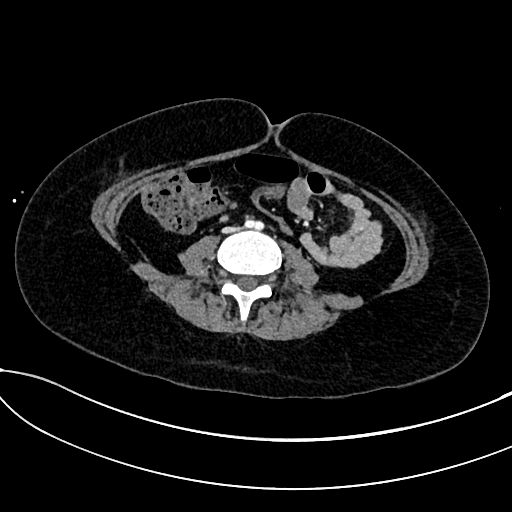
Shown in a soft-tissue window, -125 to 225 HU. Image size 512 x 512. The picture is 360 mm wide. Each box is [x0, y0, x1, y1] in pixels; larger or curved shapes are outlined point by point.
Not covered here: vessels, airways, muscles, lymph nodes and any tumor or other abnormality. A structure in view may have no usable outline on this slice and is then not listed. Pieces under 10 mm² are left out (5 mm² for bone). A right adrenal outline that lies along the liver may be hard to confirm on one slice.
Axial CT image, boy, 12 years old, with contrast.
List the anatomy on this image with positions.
Small bowel: outline 311,171 322,173 338,189 358,197 371,212 369,219 379,220 381,223 382,248 367,263 354,268 325,266 316,261 302,245 299,238 305,232 309,232 316,243 325,245 331,236 340,235 349,226 354,214 351,208 345,207 331,194 312,194 307,198 307,205 314,212 311,220 290,212 286,207 290,185
Large bowel: outline 195,166 209,167 212,171 211,185 217,186 224,196 237,204 232,209 228,208 199,220 195,231 191,234 172,233 166,230 155,216 144,210 141,195 160,180; [219, 214, 228, 222]; outline 247,152 284,156 295,160 298,164 300,172 288,184 282,197 270,199 261,195 258,198 259,204 264,209 285,219 293,235 284,233 280,229 278,222 262,212 251,199 251,194 255,188 269,184 241,175 233,169 235,159
Bone: [218, 231, 281, 274]; outline 226,283 236,285 243,292 250,292 259,286 268,285 271,290 271,294 268,297 256,298 250,304 247,316 245,319 242,319 240,307 236,298 231,294 224,294 221,291 221,289
Body surface (skin): outline 210,98 244,100 275,122 307,112 343,118 393,144 436,182 475,236 489,278 489,302 483,327 473,348 456,367 407,387 381,389 342,399 263,399 225,391 198,391 138,375 69,344 37,319 22,295 14,263 18,227 33,192 62,160 109,130 163,108